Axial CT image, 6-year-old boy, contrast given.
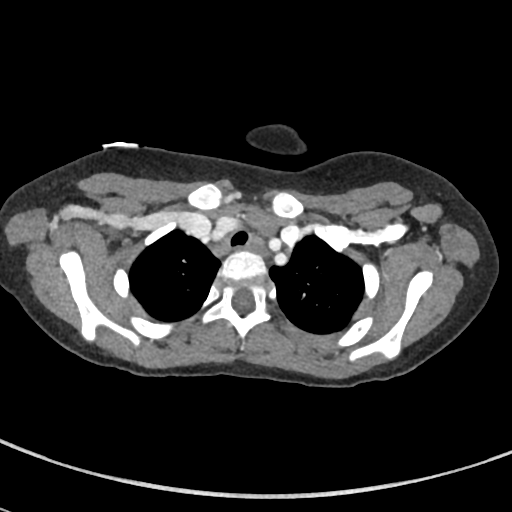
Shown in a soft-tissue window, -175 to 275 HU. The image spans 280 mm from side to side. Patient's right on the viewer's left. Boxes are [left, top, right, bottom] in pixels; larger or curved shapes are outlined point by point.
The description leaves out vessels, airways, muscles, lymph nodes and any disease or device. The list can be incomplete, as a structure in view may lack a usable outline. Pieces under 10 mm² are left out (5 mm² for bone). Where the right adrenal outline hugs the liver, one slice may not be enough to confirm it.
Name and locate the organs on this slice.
[{"structure": "spinal canal", "location": ["[232, 288, 253, 315]"]},
{"structure": "right lung", "location": ["outline 175,230 202,244 218,260 219,266 199,308 181,319 166,321 152,315 134,294 130,286 130,271 149,246"]},
{"structure": "left lung", "location": ["outline 309,234 354,259 363,275 364,296 358,310 347,327 328,335 307,333 287,320 278,308 276,289 269,277 270,267 282,265 295,244"]},
{"structure": "esophagus", "location": ["[250, 244, 266, 255]"]},
{"structure": "skeleton", "location": ["outline 68,252 75,252 79,256 84,272 86,292 92,303 110,321 133,332 139,340 137,344 104,324 98,324 95,327 95,335 93,339 87,339 83,335 81,330 82,322 80,312 72,296 67,276 59,262 62,254", "[114, 269, 128, 297]", "[131, 317, 170, 338]", "[145, 221, 175, 244]", "[188, 184, 221, 209]", "outline 227,287 230,287 232,289 230,299 231,307 241,318 245,318 256,309 254,292 252,288 262,288 265,292 264,311 269,316 269,318 252,326 243,336 229,320 223,317 205,322 203,320 204,315 222,300 224,289", "[204, 286, 218, 305]", "[221, 252, 265, 279]", "[273, 193, 302, 218]", "outline 315,229 326,233 333,239 343,244 344,247 340,251 336,250 325,240 317,235 314,230", "outline 367,317 370,317 372,321 371,325 364,335 352,344 340,345 340,339 351,327 356,322", "outline 423,271 428,271 432,274 432,282 420,296 405,325 400,340 399,351 392,357 387,357 380,351 374,351 352,360 350,359 350,355 353,351 377,341 398,322 405,309 406,294 409,283 418,273", "[363, 264, 379, 297]"]},
{"structure": "outer skin contour", "location": ["outline 270,124 289,127 300,140 299,152 286,159 284,164 308,164 359,151 391,154 445,178 485,221 498,261 491,293 469,325 416,368 390,379 347,387 317,387 224,375 141,376 92,363 68,351 50,338 1,289 1,202 24,184 118,142 232,160 266,161 268,158 255,147 252,136 257,129"]}]